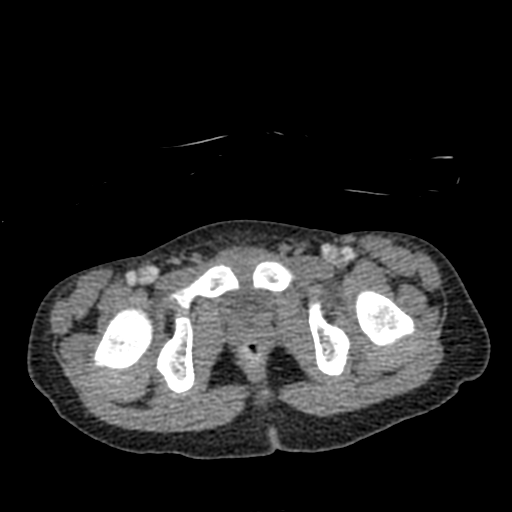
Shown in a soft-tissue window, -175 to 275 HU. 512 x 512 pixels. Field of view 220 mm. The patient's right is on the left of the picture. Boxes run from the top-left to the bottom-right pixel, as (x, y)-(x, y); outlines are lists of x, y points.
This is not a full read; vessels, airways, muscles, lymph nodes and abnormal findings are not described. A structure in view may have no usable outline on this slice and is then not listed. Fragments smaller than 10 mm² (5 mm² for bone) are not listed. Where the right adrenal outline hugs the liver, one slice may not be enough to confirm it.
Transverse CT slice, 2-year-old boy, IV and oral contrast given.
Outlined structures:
| Label | Position |
|---|---|
| Upper right femur | outline (131, 306) (143, 310) (151, 321) (152, 335) (146, 350) (138, 360) (126, 367) (117, 369) (105, 366) (96, 367) (94, 365) (94, 354) (108, 325) (120, 311) |
| Prostate gland | (226, 321)-(274, 342) |
| Bladder | (227, 288)-(269, 324) |
| Rectum | (238, 341)-(263, 364) |
| Upper left femur | (355, 291)-(413, 346) |
| Remaining bones | (157, 317)-(194, 392); outline (220, 265) (228, 267) (233, 273) (238, 284) (236, 288) (228, 289) (214, 297) (197, 294) (190, 300) (188, 303) (188, 307) (186, 308) (183, 307) (175, 297) (173, 297) (173, 294) (187, 288) (210, 268); (253, 262)-(291, 291); outline (316, 303) (319, 305) (322, 318) (331, 326) (339, 328) (345, 334) (349, 342) (343, 369) (337, 375) (324, 373) (318, 367) (316, 362) (314, 339) (309, 324) (309, 311) (311, 306) |
| Body surface (skin) | outline (228, 220) (263, 220) (339, 232) (391, 231) (429, 243) (455, 269) (483, 321) (489, 343) (483, 368) (437, 407) (349, 445) (326, 451) (280, 452) (225, 459) (139, 453) (102, 443) (70, 424) (40, 391) (28, 366) (30, 331) (46, 295) (77, 272) (145, 252) (193, 229) |